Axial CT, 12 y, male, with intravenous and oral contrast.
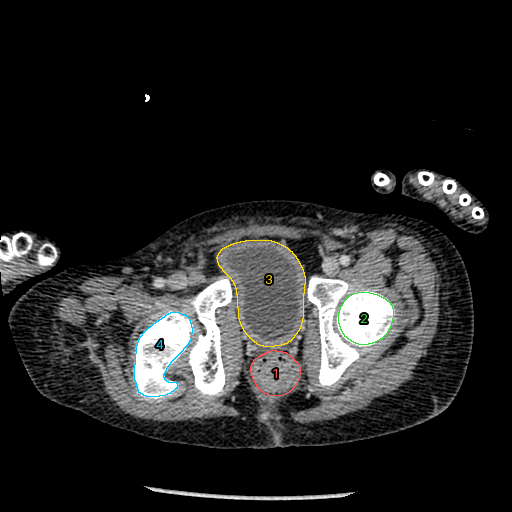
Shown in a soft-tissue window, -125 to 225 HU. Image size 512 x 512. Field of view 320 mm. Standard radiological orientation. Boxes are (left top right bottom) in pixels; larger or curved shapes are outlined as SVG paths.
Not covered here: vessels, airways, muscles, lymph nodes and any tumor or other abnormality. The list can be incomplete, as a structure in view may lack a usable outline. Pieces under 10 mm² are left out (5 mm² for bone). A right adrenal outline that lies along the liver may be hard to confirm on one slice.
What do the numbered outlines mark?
1: rectum
2: head of the left femur
3: bladder
4: upper right femur
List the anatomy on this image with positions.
| Structure | Location |
|---|---|
| Upper right femur | outline M170 312L186 315L192 327L190 341L170 363L163 376L167 381L176 382L178 385L165 395L146 396L138 392L134 380L136 345L139 337L148 327Z; area 13.0 cm² |
| Bladder | outline M245 240L277 242L292 251L303 269V318L299 330L287 343L259 345L240 324L235 286L218 265L216 257L222 248Z; area 27.1 cm² |
| Rectum | outline M271 350L286 352L299 364L300 367V374L297 383L289 392L283 395H269L261 391L256 386L250 372V366L253 360Z; area 7.0 cm² |
| Head of the left femur | outline M357 292L377 294L389 301L393 308V318L389 330L382 338L372 343L358 344L351 341L344 336L338 323V312L343 301L349 295Z; area 9.3 cm² |
| Remaining bones | outline M20 233L27 235L31 240L28 252L22 255L14 254L8 260L1 258L0 246L3 237H6L11 243L13 237Z; outline M45 243L51 244L55 248L56 257L55 260L51 263L43 265L39 261L38 249L41 245Z; outline M221 279L228 280L232 295L228 303L218 306L214 310L213 316L220 331V356L225 379L220 391L215 394H206L196 387L195 377L189 362L190 352L197 343L198 337L200 335L205 336L207 331L199 319L193 302L207 287Z; outline M313 277L341 280L347 284V289L334 308L332 329L345 344L353 348L359 355L342 372L339 378L329 385H322L319 380L321 365L319 310L309 300L307 293L309 281Z; (375 175 389 185); (418 172 434 186); (442 180 456 194); (459 194 470 205); (472 207 483 218) |
| Body surface (skin) | outline M253 200H294L353 212L401 214L428 222L449 237L469 279L473 340L463 381L452 401L441 412L408 429L343 445L213 450L164 443L107 425L56 403L40 391L22 359L10 325L13 296L1 287V234L26 230L45 236L57 247L64 266H76L125 256L195 214Z; outline M414 170L437 172L462 185L485 208L487 213L485 225L477 231L460 229L434 206L413 199L398 190L381 191L374 184V177L380 172L400 177Z |